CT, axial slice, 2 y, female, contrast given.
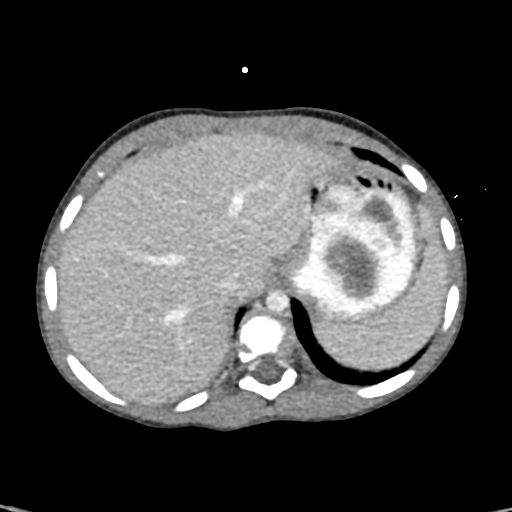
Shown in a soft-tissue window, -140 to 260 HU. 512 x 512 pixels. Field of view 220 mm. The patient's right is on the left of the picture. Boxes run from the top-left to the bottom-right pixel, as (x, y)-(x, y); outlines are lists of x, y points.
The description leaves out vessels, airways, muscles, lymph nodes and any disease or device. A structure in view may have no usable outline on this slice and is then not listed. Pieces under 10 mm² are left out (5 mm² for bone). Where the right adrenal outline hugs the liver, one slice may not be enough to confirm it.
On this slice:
- Spinal canal: (253, 359)-(283, 384)
- Left lung: outline (296, 306) (300, 308) (304, 313) (312, 344) (317, 349) (317, 353) (322, 358) (326, 359) (342, 374) (348, 376) (353, 375) (357, 378) (360, 377) (363, 379) (370, 379) (363, 381) (347, 381) (333, 377) (323, 371) (312, 358) (309, 351) (305, 347) (298, 335) (296, 324) (294, 321) (294, 307); 1.8 cm²
- Liver: outline (231, 131) (292, 136) (329, 148) (345, 161) (323, 170) (310, 181) (299, 237) (295, 245) (270, 268) (264, 292) (237, 307) (228, 353) (213, 380) (196, 393) (173, 401) (155, 404) (129, 401) (105, 387) (74, 356) (66, 343) (57, 305) (58, 265) (64, 242) (84, 203) (128, 162) (176, 140); 91.9 cm²
- Spleen: outline (419, 201) (433, 216) (450, 269) (449, 288) (439, 320) (427, 341) (399, 365) (381, 370) (344, 365) (324, 349) (313, 323) (363, 322) (387, 312) (405, 297) (424, 257) (424, 239) (417, 208); 15.1 cm²
- Stomach: outline (344, 165) (368, 166) (395, 179) (411, 202) (421, 238) (418, 264) (407, 289) (389, 307) (360, 320) (319, 316) (279, 275) (281, 264) (297, 247) (304, 233) (313, 181) (324, 172); 29.8 cm²
- Bones: (44, 267)-(56, 310); (60, 195)-(82, 230); outline (69, 355) (73, 356) (110, 394) (122, 400) (124, 403) (121, 404) (111, 402) (87, 387) (72, 371) (67, 360) (67, 357); (176, 392)-(207, 411); (239, 316)-(284, 361); outline (289, 368) (291, 368) (296, 373) (293, 383) (288, 388) (282, 390) (271, 399) (264, 397) (261, 394) (254, 391) (244, 389) (239, 385) (240, 380) (246, 376) (250, 376) (257, 382) (268, 386) (275, 384) (281, 380) (282, 376); outline (409, 370) (412, 370) (414, 372) (412, 376) (403, 385) (388, 393) (374, 397) (363, 397) (358, 393) (358, 391) (363, 388) (374, 386); (402, 164)-(426, 191); (440, 218)-(454, 249); (443, 286)-(458, 329)
- Skin surface: outline (184, 107) (222, 110) (314, 107) (340, 112) (380, 132) (430, 174) (457, 221) (465, 253) (467, 285) (457, 336) (440, 364) (421, 383) (397, 399) (351, 418) (277, 421) (234, 430) (210, 430) (159, 428) (130, 421) (98, 407) (64, 379) (45, 347) (36, 308) (38, 259) (50, 220) (82, 165) (106, 138) (143, 115)